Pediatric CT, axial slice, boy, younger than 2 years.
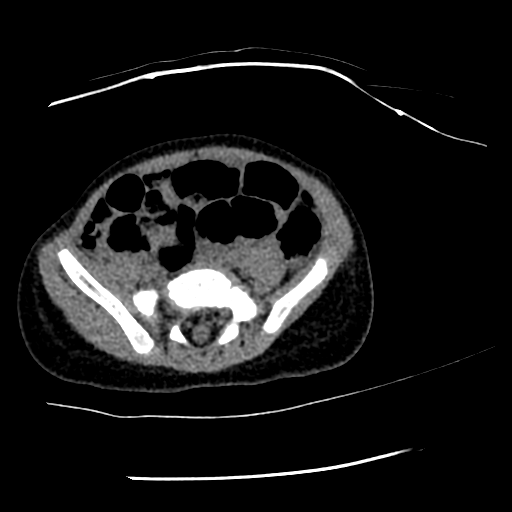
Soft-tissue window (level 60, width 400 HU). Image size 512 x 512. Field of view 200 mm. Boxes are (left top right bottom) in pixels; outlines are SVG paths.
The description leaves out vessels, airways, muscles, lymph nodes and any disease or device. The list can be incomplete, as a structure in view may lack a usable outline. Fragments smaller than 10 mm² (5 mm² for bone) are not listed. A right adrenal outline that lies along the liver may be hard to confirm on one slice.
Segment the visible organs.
Small intestine at outline M202 158H217L233 164L256 158L273 160L290 171L314 196L316 208L312 209L301 200L294 201L270 234L225 264L201 259L198 209L183 200L176 204L173 223V234L181 249L176 255L153 261L134 253L93 255L79 247L80 229L88 212L104 188L119 175L128 171H157Z. Large intestine at outline M180 202L193 207L196 211V252L193 259L184 269L178 273H170L162 267L161 262L174 258L181 254L183 251L182 244L176 236V223Z; (272 203 322 268). The skeleton is at outline M63 249H66L98 283L115 296L147 333L153 342L152 347L147 353H139L136 351L115 318L73 282L58 256V253Z; (133 290 157 316); outline M196 269H212L226 277L234 276L239 281L242 290L256 306L255 315L248 320L238 321L236 323L237 335L225 343L221 344L218 340L233 320V312L229 307H215L205 312L196 311L186 315L177 306H173L166 296L167 285L172 280Z; (170 325 185 342); outline M319 258L325 260L327 268V273L325 276L319 283L298 300L275 331L269 333L267 332L263 328V326L270 315L275 302L294 288L308 274Z. The outer skin contour is at outline M212 134H241L270 144L320 170L341 191L363 233L373 284L371 321L359 348L340 365L313 375L175 393L102 389L67 381L47 371L28 350L18 321V284L34 243L97 180L131 154L170 140Z.